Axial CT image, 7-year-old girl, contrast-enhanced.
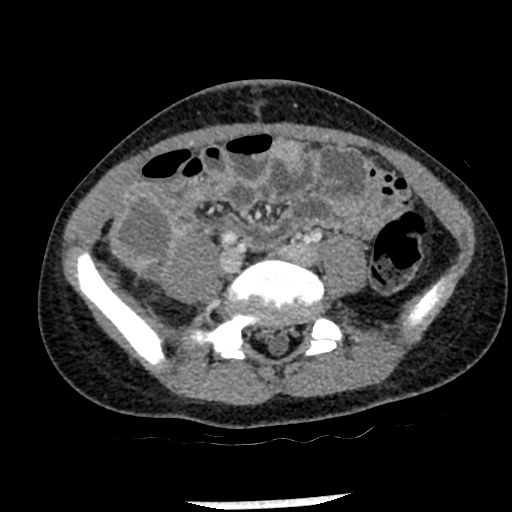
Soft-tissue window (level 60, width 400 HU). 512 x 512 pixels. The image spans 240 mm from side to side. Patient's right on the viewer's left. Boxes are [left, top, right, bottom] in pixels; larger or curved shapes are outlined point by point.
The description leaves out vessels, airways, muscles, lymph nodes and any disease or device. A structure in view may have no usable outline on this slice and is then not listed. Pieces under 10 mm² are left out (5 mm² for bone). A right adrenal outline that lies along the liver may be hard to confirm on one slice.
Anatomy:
[{"structure": "small intestine", "location": ["outline 253,133 283,136 314,149 326,144 339,144 360,150 373,157 382,169 401,174 411,186 413,203 387,217 368,242 308,222 272,249 252,249 237,233 217,229 216,218 232,210 228,203 217,199 198,205 194,225 180,233 164,201 202,178 206,167 200,150 213,142"], "area": "40.7 cm²"},
{"structure": "large intestine", "location": ["outline 179,147 195,150 201,157 204,171 196,181 163,200 177,237 165,275 159,281 152,281 136,274 115,256 109,244 109,229 126,190 144,162 153,154", "outline 405,208 413,208 425,218 424,258 414,279 399,293 385,297 377,293 368,281 372,242 380,226"], "area": "24.6 cm²"},
{"structure": "bones", "location": ["outline 82,255 89,257 104,283 155,333 162,353 160,360 152,363 138,353 114,323 83,292 78,279 78,259", "outline 237,315 251,316 254,318 251,323 245,325 241,329 240,349 243,354 241,358 224,357 215,349 211,342 199,341 195,337 198,333 205,335 212,332 220,325 229,321", "outline 268,260 287,262 309,271 322,285 321,296 310,303 296,298 289,303 276,305 272,301 265,301 259,295 253,294 240,299 232,293 232,284 245,270", "[307, 319, 340, 354]", "[411, 288, 437, 322]"]},
{"structure": "skin surface", "location": ["outline 263,78 311,84 355,102 430,154 469,187 495,224 510,265 510,300 491,345 468,370 440,387 322,421 223,430 180,419 127,415 94,403 76,391 58,372 46,351 38,323 37,297 42,261 60,209 76,186 111,149 158,112 217,84"]}]